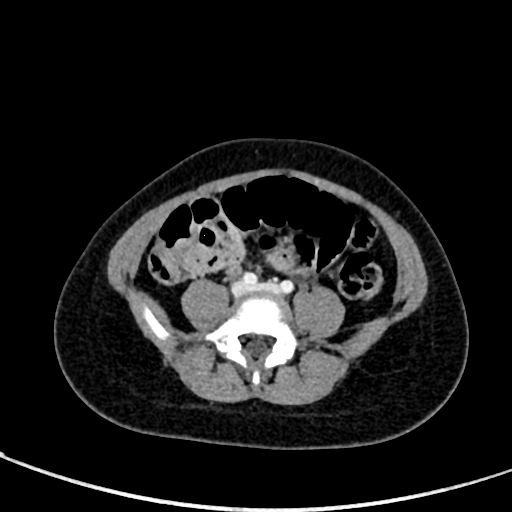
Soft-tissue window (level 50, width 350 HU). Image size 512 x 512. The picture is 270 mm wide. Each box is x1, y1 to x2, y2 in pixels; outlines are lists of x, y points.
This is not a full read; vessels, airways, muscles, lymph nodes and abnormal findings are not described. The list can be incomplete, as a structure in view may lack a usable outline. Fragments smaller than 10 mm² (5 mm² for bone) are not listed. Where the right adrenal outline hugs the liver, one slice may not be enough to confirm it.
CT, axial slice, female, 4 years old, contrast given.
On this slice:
- Small intestine: outline [201, 195, 215, 196, 226, 219, 245, 235, 245, 261, 235, 272, 211, 271, 188, 277, 179, 268, 171, 265, 166, 257, 179, 240, 187, 240, 190, 237, 193, 213, 189, 202, 192, 198] with a hole [203, 224, 210, 226, 217, 233, 216, 243, 209, 248, 202, 246, 196, 240, 197, 230]; outline [349, 205, 353, 207, 357, 216, 370, 217, 376, 223, 378, 234, 375, 241, 366, 249, 348, 249, 320, 277, 302, 279, 299, 275, 300, 255, 289, 236, 289, 230, 291, 228, 313, 238, 331, 236, 346, 225, 349, 217]
- Large intestine: outline [182, 203, 187, 204, 190, 209, 191, 221, 188, 225, 190, 234, 187, 238, 178, 238, 172, 248, 165, 254, 167, 263, 173, 269, 178, 270, 181, 273, 182, 279, 175, 285, 163, 285, 152, 276, 148, 269, 148, 254, 159, 227, 170, 212]; x1=198 y1=226 x2=215 y2=246; outline [276, 174, 301, 178, 340, 199, 347, 207, 344, 225, 322, 237, 290, 226, 261, 225, 245, 231, 235, 226, 222, 209, 223, 192, 231, 186]; x1=255 y1=232 x2=299 y2=275; x1=335 y1=251 x2=383 y2=301
- Skeleton: x1=145 y1=308 x2=167 y2=338; outline [253, 299, 273, 302, 279, 310, 280, 317, 278, 320, 287, 326, 295, 341, 291, 357, 283, 363, 270, 367, 265, 365, 277, 339, 270, 334, 250, 331, 237, 337, 241, 347, 239, 352, 245, 360, 245, 365, 229, 358, 226, 352, 218, 349, 214, 340, 207, 338, 209, 334, 235, 318, 242, 310, 242, 305, 245, 302]; x1=253 y1=372 x2=259 y2=383
- Outer skin contour: outline [248, 137, 312, 140, 363, 158, 410, 198, 441, 243, 465, 307, 467, 357, 459, 382, 447, 401, 411, 431, 372, 445, 326, 450, 260, 449, 159, 437, 131, 431, 108, 421, 86, 405, 66, 380, 54, 346, 54, 316, 64, 283, 92, 236, 121, 204, 185, 157, 212, 144]